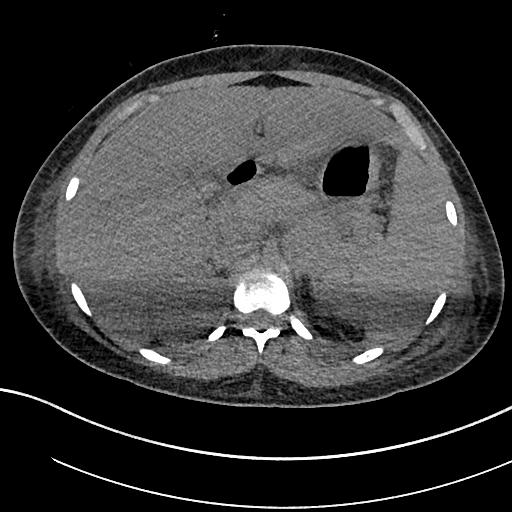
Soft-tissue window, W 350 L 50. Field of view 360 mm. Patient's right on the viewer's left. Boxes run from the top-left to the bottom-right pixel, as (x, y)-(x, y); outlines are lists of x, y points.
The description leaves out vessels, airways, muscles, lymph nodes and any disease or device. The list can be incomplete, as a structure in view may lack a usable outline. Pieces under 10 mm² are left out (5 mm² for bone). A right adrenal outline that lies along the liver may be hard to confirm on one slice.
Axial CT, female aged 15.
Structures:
- Liver: outline (226, 87) (319, 87) (345, 92) (391, 119) (406, 134) (413, 147) (408, 145) (399, 149) (383, 139) (351, 137) (335, 143) (320, 157) (300, 167) (281, 167) (257, 155) (231, 163) (225, 170) (221, 187) (210, 201) (209, 216) (215, 237) (235, 256) (233, 263) (220, 273) (170, 275) (152, 285) (145, 298) (151, 339) (137, 349) (124, 349) (100, 326) (85, 294) (70, 273) (68, 220) (72, 200) (86, 180) (95, 151) (147, 106) (174, 94)
- Right kidney: outline (178, 276) (215, 276) (224, 280) (227, 291) (220, 312) (205, 331) (186, 343) (167, 345) (162, 343) (152, 330) (147, 299) (154, 286) (167, 278)
- Duodenum: outline (253, 157) (259, 159) (262, 172) (258, 177) (242, 185) (230, 200) (230, 212) (236, 240) (232, 244) (226, 245) (216, 236) (210, 215) (212, 201) (223, 186) (228, 168) (236, 162)
- Pancreas: outline (269, 176) (290, 178) (302, 185) (343, 234) (380, 233) (382, 239) (357, 261) (330, 269) (317, 263) (283, 220) (255, 231) (237, 230) (232, 211) (234, 196) (251, 182)
- Spinal canal: (250, 309)-(273, 328)
- Stomach: outline (356, 141) (369, 142) (377, 148) (380, 188) (373, 208) (349, 231) (344, 232) (320, 200) (292, 174) (316, 162) (338, 145)
- Left adrenal gland: (295, 282)-(304, 302)
- Spleen: outline (407, 149) (423, 159) (439, 185) (453, 239) (451, 262) (443, 287) (420, 331) (366, 333) (340, 316) (327, 299) (315, 297) (313, 285) (320, 278) (358, 262) (385, 239) (390, 226) (396, 164)
- Left kidney: (313, 300)-(333, 317)
- Bones: (66, 178)-(78, 199); outline (73, 284) (79, 288) (84, 297) (89, 313) (84, 311) (76, 301) (72, 293); outline (139, 99) (141, 99) (142, 104) (139, 107) (136, 107) (126, 118) (121, 119) (120, 113) (127, 106); outline (143, 349) (151, 350) (167, 358) (168, 361) (165, 363) (161, 363) (148, 359) (141, 353) (140, 351); (150, 95)-(159, 102); (209, 326)-(224, 340); (234, 272)-(289, 313); outline (245, 328) (253, 328) (260, 334) (271, 328) (279, 330) (279, 333) (275, 337) (269, 337) (264, 342) (262, 350) (259, 351) (255, 339) (250, 335) (244, 334) (243, 330); outline (293, 317) (300, 321) (309, 332) (311, 335) (310, 339) (301, 336) (294, 329) (291, 322); outline (374, 348) (381, 348) (382, 351) (373, 359) (362, 363) (358, 363) (354, 360) (357, 356); (376, 100)-(382, 104); outline (392, 104) (404, 108) (409, 121) (420, 133) (424, 143) (424, 149) (421, 152) (414, 148) (412, 141) (402, 129) (402, 126) (398, 123) (390, 108); outline (442, 294) (445, 295) (445, 300) (440, 310) (430, 321) (427, 322) (436, 300); (446, 202)-(456, 224)
- Skin surface: outline (229, 44) (307, 46) (368, 62) (404, 84) (453, 143) (485, 207) (503, 265) (503, 301) (497, 324) (479, 352) (460, 369) (424, 387) (357, 405) (216, 405) (165, 395) (111, 377) (71, 355) (34, 316) (18, 285) (12, 247) (22, 201) (48, 155) (89, 110) (131, 78) (170, 58)